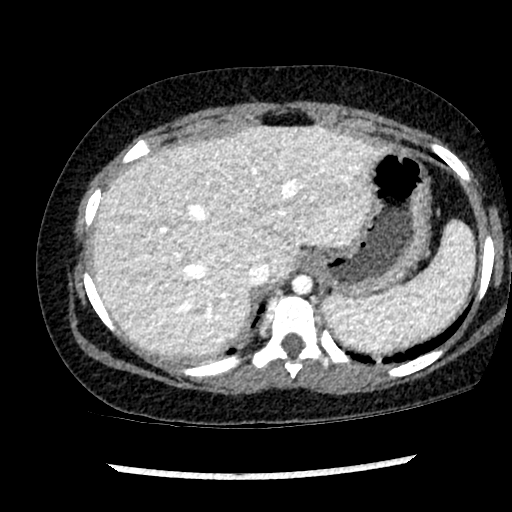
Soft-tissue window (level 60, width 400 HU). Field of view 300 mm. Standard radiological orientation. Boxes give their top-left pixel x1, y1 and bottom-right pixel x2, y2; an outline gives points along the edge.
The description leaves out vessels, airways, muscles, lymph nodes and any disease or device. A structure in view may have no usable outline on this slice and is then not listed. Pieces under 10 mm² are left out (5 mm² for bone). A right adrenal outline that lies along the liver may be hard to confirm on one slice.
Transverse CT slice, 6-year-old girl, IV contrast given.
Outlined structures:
[{"structure": "vertebral canal", "location": ["x1=280 y1=331 x2=306 y2=357"]},
{"structure": "left lung", "location": ["outline [453, 326, 455, 326, 453, 332, 439, 344, 431, 348, 423, 350, 419, 349, 424, 348, 429, 342, 441, 336]"]},
{"structure": "esophagus", "location": ["x1=306 y1=251 x2=325 y2=267"]},
{"structure": "liver", "location": ["outline [257, 126, 331, 128, 390, 148, 369, 167, 369, 201, 361, 232, 345, 247, 300, 248, 292, 271, 282, 280, 254, 294, 243, 324, 219, 351, 202, 357, 170, 358, 141, 348, 124, 333, 113, 317, 96, 277, 95, 226, 106, 191, 125, 170, 160, 150, 227, 136]"]},
{"structure": "spleen", "location": ["outline [453, 217, 463, 221, 472, 231, 476, 258, 465, 302, 449, 325, 415, 346, 390, 354, 368, 354, 342, 346, 324, 322, 320, 312, 322, 300, 327, 295, 368, 298, 415, 278, 434, 257, 444, 226]"]},
{"structure": "stomach", "location": ["outline [394, 151, 407, 152, 420, 159, 430, 177, 431, 227, 427, 250, 405, 279, 382, 291, 363, 296, 337, 291, 329, 286, 320, 270, 327, 258, 324, 250, 347, 248, 361, 236, 371, 202, 370, 169, 382, 155]"]},
{"structure": "bone", "location": ["outline [85, 274, 87, 274, 94, 283, 98, 295, 102, 299, 102, 303, 106, 309, 113, 329, 111, 329, 101, 319, 94, 309, 85, 290]", "outline [98, 189, 101, 194, 101, 199, 96, 210, 96, 213, 91, 223, 88, 225, 85, 220, 85, 207, 91, 195]", "outline [140, 140, 143, 140, 145, 142, 149, 151, 145, 155, 133, 159, 131, 161, 125, 162, 124, 156]", "outline [231, 357, 235, 357, 238, 361, 234, 366, 220, 373, 205, 376, 194, 376, 185, 373, 185, 370, 205, 365, 210, 361, 219, 361]", "outline [289, 296, 300, 298, 311, 306, 314, 318, 313, 324, 316, 330, 316, 345, 320, 354, 316, 358, 308, 357, 301, 359, 299, 355, 306, 346, 305, 342, 296, 332, 288, 332, 279, 343, 286, 353, 286, 357, 277, 357, 265, 365, 257, 367, 253, 363, 253, 357, 267, 345, 272, 337, 274, 307, 281, 298]", "x1=285 y1=362 x2=301 y2=377", "outline [325, 330, 330, 335, 336, 346, 343, 352, 348, 360, 347, 361, 334, 362, 332, 360, 321, 343, 321, 337]", "x1=324 y1=358 x2=327 y2=365", "outline [439, 351, 441, 353, 436, 359, 428, 365, 414, 372, 402, 376, 394, 376, 389, 373, 393, 368, 397, 368, 403, 364, 406, 364, 432, 352]", "outline [435, 144, 448, 150, 462, 163, 468, 173, 468, 179, 463, 179, 434, 151, 432, 146]", "outline [488, 237, 491, 239, 493, 243, 494, 258, 487, 287, 483, 295, 480, 297, 479, 292, 484, 249, 483, 247]"]},
{"structure": "body surface (skin)", "location": ["outline [303, 64, 366, 68, 404, 78, 449, 102, 479, 133, 510, 214, 511, 239, 510, 299, 483, 371, 470, 388, 438, 401, 381, 415, 308, 425, 198, 427, 155, 421, 108, 406, 73, 375, 60, 357, 48, 333, 38, 298, 38, 235, 48, 200, 64, 166, 85, 134, 105, 112, 126, 96, 154, 82, 219, 68]"]}]